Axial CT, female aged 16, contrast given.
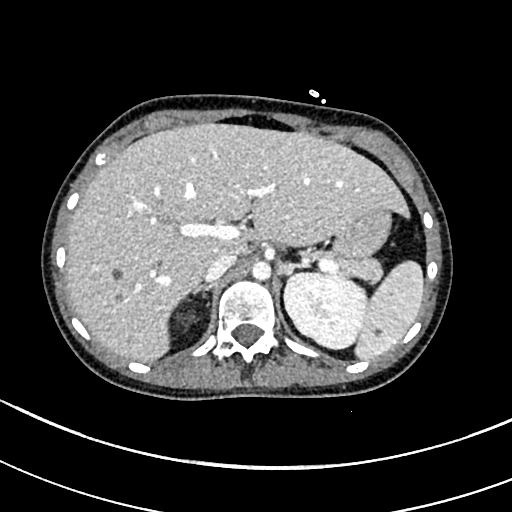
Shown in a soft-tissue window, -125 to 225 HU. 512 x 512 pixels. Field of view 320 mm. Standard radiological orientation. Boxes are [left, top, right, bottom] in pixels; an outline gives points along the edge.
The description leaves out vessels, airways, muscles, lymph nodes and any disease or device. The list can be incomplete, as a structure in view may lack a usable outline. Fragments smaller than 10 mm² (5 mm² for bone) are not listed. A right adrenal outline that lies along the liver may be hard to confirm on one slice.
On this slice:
[{"structure": "liver", "location": ["outline 206,123 298,132 345,146 385,172 403,196 409,217 392,209 376,208 362,214 335,235 308,246 296,247 262,237 239,253 219,257 169,315 166,321 169,347 166,351 150,363 137,362 102,347 70,303 65,271 70,221 87,185 125,147 155,132"]},
{"structure": "right adrenal gland", "location": ["[192, 282, 214, 294]"]},
{"structure": "spinal canal", "location": ["outline 244,323 253,324 257,326 260,331 259,337 252,344 241,344 234,337 235,328"]},
{"structure": "left adrenal gland", "location": ["outline 278,260 291,263 310,264 312,266 295,267 290,274 277,274 276,266"]},
{"structure": "left kidney", "location": ["outline 298,272 342,276 363,289 367,299 366,309 351,344 340,349 328,348 303,334 295,326 286,310 283,292 287,281"]},
{"structure": "pancreas", "location": ["outline 316,250 331,251 338,256 346,258 376,258 381,264 383,274 376,283 370,284 365,280 344,271 339,264 333,259 309,257 310,252"]},
{"structure": "stomach", "location": ["outline 376,211 390,213 391,225 385,241 375,252 365,256 344,256 333,251 332,247 334,240 343,230 360,218"]},
{"structure": "spleen", "location": ["outline 404,261 417,263 422,272 422,295 417,314 393,345 374,357 359,359 355,355 355,348 370,300 388,274"]},
{"structure": "skeleton", "location": ["[56, 247, 64, 267]", "[67, 193, 78, 209]", "[72, 318, 89, 339]", "[96, 154, 105, 164]", "[129, 362, 149, 372]", "[193, 336, 215, 355]", "outline 238,282 250,282 263,287 268,292 273,307 274,322 271,330 276,344 272,345 267,353 260,351 254,353 249,361 246,361 239,351 234,351 228,356 223,355 220,358 214,353 218,345 217,335 221,319 219,315 220,300 223,294 with a hole 249,323 259,326 265,333 246,349 230,335 230,332 237,325 243,327", "[286, 339, 317, 356]", "[347, 361, 368, 373]", "[403, 323, 420, 342]", "[423, 213, 432, 228]", "[427, 262, 437, 278]"]},
{"structure": "outer skin contour", "location": ["outline 176,94 246,94 352,110 380,120 407,145 425,171 445,214 453,273 447,303 433,336 400,375 376,389 339,397 233,396 181,401 119,387 89,369 70,348 48,304 40,265 42,240 52,203 82,153 119,116 147,100"]}]